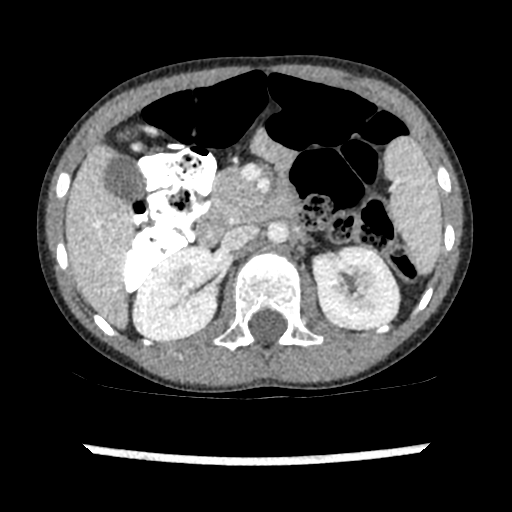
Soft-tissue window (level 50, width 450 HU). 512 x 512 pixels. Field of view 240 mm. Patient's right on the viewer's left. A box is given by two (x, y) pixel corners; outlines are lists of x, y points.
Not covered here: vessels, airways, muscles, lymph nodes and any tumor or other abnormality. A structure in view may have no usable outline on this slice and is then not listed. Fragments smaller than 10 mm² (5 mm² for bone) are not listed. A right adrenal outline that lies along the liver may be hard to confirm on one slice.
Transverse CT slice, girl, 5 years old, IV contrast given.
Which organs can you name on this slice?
Spinal canal, liver, gallbladder, spleen, pancreas, duodenum, small intestine, large intestine, right kidney and left kidney.
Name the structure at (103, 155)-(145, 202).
Gallbladder.
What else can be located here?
Spinal canal: (249, 307)-(286, 342)
Liver: outline (99, 145) (118, 151) (103, 165) (103, 188) (114, 199) (129, 204) (132, 211) (133, 227) (123, 266) (127, 302) (127, 326) (123, 329) (104, 318) (81, 294) (72, 274) (66, 240) (66, 205) (74, 177) (86, 156)
Spleen: outline (402, 136) (412, 138) (419, 144) (435, 178) (440, 197) (442, 245) (437, 265) (427, 275) (418, 268) (392, 215) (389, 196) (396, 182) (383, 173) (385, 146)
Pancreas: (212, 167)-(263, 216)
Duodenum: outline (278, 195) (286, 196) (291, 201) (293, 215) (236, 226) (231, 229) (215, 247) (207, 247) (200, 243) (196, 230) (197, 225) (210, 207) (226, 216) (242, 218) (256, 211) (269, 198)
Small intestine: (115, 123)-(142, 143); outline (258, 129) (261, 129) (265, 136) (271, 142) (293, 154) (289, 160) (285, 172) (285, 180) (289, 192) (288, 195) (276, 190) (274, 181) (274, 170) (272, 164) (268, 160) (254, 154) (250, 150) (251, 138) (254, 132)
Large intestine: outline (255, 68) (286, 72) (349, 88) (406, 121) (412, 135) (398, 135) (381, 148) (376, 189) (384, 196) (391, 218) (417, 268) (419, 279) (416, 283) (401, 280) (386, 259) (367, 245) (335, 244) (325, 232) (310, 231) (298, 225) (296, 205) (287, 180) (295, 153) (270, 139) (260, 125) (237, 145) (213, 152) (217, 167) (210, 187) (210, 205) (195, 223) (196, 242) (162, 259) (129, 294) (124, 271) (134, 232) (132, 205) (144, 197) (148, 188) (137, 157) (161, 137) (156, 127) (140, 118) (139, 109) (171, 91) (210, 84)
Right kidney: outline (192, 246) (210, 250) (218, 267) (215, 313) (206, 326) (190, 335) (161, 341) (150, 339) (141, 334) (132, 322) (131, 310) (136, 291) (161, 262)
Left kidney: outline (343, 246) (360, 246) (371, 250) (386, 263) (393, 275) (400, 292) (400, 305) (395, 318) (385, 325) (369, 330) (352, 330) (334, 325) (324, 315) (312, 273) (312, 258) (315, 254) (336, 251)
Bones: (56, 174)-(69, 196); (56, 245)-(67, 267); (95, 316)-(112, 334); outline (261, 254) (275, 254) (294, 267) (299, 278) (299, 315) (305, 328) (322, 339) (319, 343) (283, 344) (280, 339) (288, 326) (287, 320) (281, 312) (267, 305) (261, 306) (248, 320) (247, 326) (252, 337) (250, 343) (233, 349) (215, 343) (214, 340) (225, 332) (235, 319) (235, 292) (240, 273) (252, 258); (419, 291)-(431, 308); (438, 169)-(450, 190); (444, 226)-(453, 248)
Skin surface: outline (291, 55) (334, 57) (379, 69) (405, 85) (437, 121) (460, 164) (471, 204) (472, 246) (461, 285) (442, 319) (418, 346) (382, 371) (349, 385) (317, 390) (256, 389) (200, 393) (154, 383) (112, 361) (85, 341) (65, 318) (50, 292) (40, 264) (36, 231) (39, 195) (48, 166) (74, 124) (105, 94) (135, 76) (189, 60)